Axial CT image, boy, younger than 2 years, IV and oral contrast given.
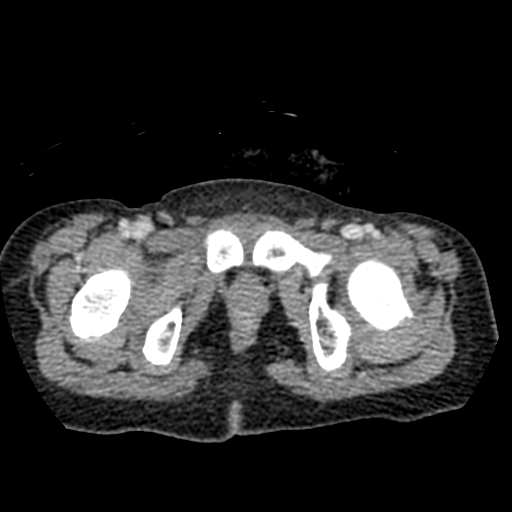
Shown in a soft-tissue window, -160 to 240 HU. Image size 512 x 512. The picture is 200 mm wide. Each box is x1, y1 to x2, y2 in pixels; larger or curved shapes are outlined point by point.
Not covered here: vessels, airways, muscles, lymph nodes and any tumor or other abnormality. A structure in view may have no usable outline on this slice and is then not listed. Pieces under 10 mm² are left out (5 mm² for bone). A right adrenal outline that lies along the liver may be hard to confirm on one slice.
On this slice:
Right proximal femur: outline [109, 269, 121, 269, 129, 278, 130, 294, 127, 306, 118, 324, 108, 332, 98, 337, 78, 337, 74, 334, 69, 319, 72, 299, 90, 276]
Prostate: x1=227 y1=270 x2=267 y2=312
Left proximal femur: outline [372, 258, 384, 262, 395, 271, 403, 297, 413, 314, 412, 318, 404, 319, 387, 330, 378, 328, 365, 318, 354, 306, 347, 292, 347, 283, 352, 270, 361, 262]
Other bones: x1=143 y1=308 x2=181 y2=364; x1=207 y1=230 x2=243 y2=272; outline [268, 231, 283, 232, 312, 252, 328, 255, 330, 258, 316, 275, 311, 275, 309, 269, 298, 261, 285, 270, 275, 270, 266, 265, 255, 264, 253, 262, 254, 247, 258, 240]; x1=309 y1=283 x2=350 y2=370
Skin surface: outline [237, 172, 312, 180, 371, 209, 433, 218, 466, 238, 475, 250, 487, 279, 496, 331, 487, 363, 473, 389, 459, 405, 414, 421, 359, 420, 216, 442, 189, 441, 150, 433, 90, 433, 75, 429, 58, 417, 34, 383, 1, 306, 5, 302, 0, 271, 1, 241, 29, 216, 55, 204, 91, 198, 142, 203, 188, 184]